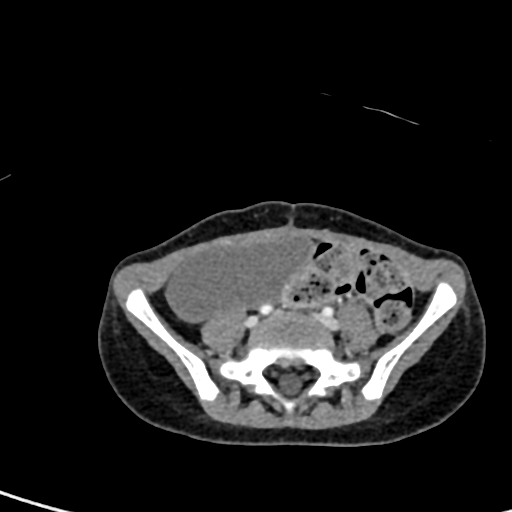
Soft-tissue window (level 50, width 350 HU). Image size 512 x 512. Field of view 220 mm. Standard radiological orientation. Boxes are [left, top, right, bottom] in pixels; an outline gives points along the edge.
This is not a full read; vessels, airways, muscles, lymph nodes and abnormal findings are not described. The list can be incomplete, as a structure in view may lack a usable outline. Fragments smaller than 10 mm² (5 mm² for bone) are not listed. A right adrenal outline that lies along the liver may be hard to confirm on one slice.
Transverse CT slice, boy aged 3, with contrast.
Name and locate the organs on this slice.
| Label | Position |
|---|---|
| Large intestine | outline 323,238 380,250 404,267 413,285 414,300 411,317 402,330 380,332 375,324 373,307 355,291 304,308 281,301 289,280 306,264 315,244 |
| Urinary bladder | outline 298,235 310,241 312,250 300,269 287,280 277,301 228,307 196,321 185,319 173,310 167,295 169,279 174,270 195,252 211,246 274,241 |
| Skeleton | outline 135,290 140,290 142,292 153,314 171,337 203,363 207,375 218,390 213,399 203,399 200,396 196,384 180,356 160,336 128,309 126,305 128,297; outline 256,348 266,350 286,349 290,351 324,349 331,354 336,362 344,365 357,364 359,374 354,379 343,381 337,385 326,386 322,395 310,394 310,390 321,375 319,369 299,355 280,355 261,371 274,394 259,393 255,390 255,384 244,384 237,379 225,376 220,370 222,365 227,362 238,363 244,361 250,352; outline 441,283 447,284 451,288 455,295 455,303 430,324 399,355 385,380 381,395 378,398 366,398 362,390 371,379 378,361 387,352 400,344 414,330 425,315 436,290 |
| Outer skin contour | outline 272,201 316,203 340,208 424,244 446,250 463,262 482,309 486,345 479,381 452,415 421,433 385,444 355,447 246,446 211,443 167,431 143,420 124,404 106,376 98,348 100,316 114,270 132,254 208,216 |